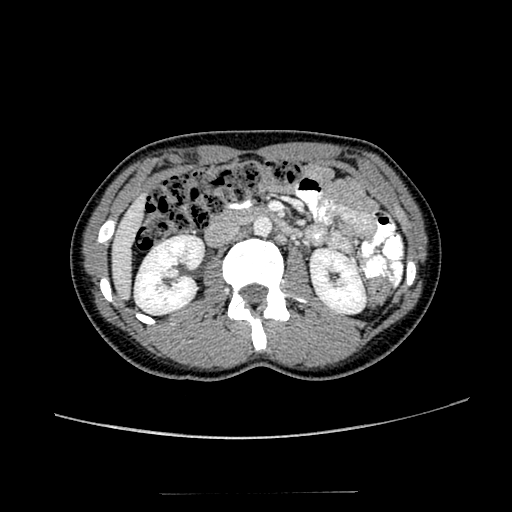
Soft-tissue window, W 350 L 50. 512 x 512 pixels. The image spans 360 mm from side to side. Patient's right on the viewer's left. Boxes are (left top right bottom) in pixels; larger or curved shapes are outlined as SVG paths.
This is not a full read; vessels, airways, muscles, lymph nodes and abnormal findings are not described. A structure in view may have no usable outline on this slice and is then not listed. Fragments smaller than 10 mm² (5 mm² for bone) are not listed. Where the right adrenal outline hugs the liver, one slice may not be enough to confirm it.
Transverse CT slice, female, 16 years old, IV and oral contrast given.
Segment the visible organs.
| Structure | Location |
|---|---|
| Liver | outline M143 192L145 197L141 223L129 249V291L128 298L125 301L118 293L114 282L112 247L122 218Z; 8.7 cm² |
| Large intestine | outline M236 158L257 161L301 159L307 163L293 187L273 189L248 199L232 201L195 233L173 234L158 241L145 254L134 252L133 244L142 225L148 194L159 182L192 168Z; outline M375 278L389 279L395 290L378 305L371 308L368 305L367 288L370 280Z; 41.8 cm² |
| Right kidney | outline M184 234L198 237L205 245L204 254L195 268L180 264L173 267L180 276L191 277L197 290L191 300L179 309L163 315H151L134 301L133 288L140 265L154 247L170 237Z; 20.2 cm² |
| Duodenum | outline M255 208H260L267 211L292 231L290 233L285 232L266 215H257L247 223H238L227 216V213L231 210L237 211Z; 2.8 cm² |
| Small intestine | (228 199 255 207); outline M313 164L331 168L333 179L344 176L357 179L366 194L392 216L403 244L400 260L403 270L397 286L386 275L365 277L356 245L353 253H346L327 244L317 246L306 237L304 228L312 222V214L291 192L305 174L306 167Z; 37.2 cm² |
| Spinal canal | outline M251 283L262 284L265 287V295L263 299L259 302H250L243 295V288Z |
| Left kidney | outline M320 247L334 249L347 256L354 263L366 297L365 307L361 311L354 314L341 313L329 307L317 296L310 276L309 259L311 254Z; 14.0 cm² |
| Bones | outline M108 221L113 222V232L108 239L101 242L98 239L100 229Z; (100 279 112 300); (136 313 154 324); outline M249 239L271 242L281 255L283 261L281 278L283 281L279 284V290L289 314L286 320H275L264 315L268 303L266 299L268 288L263 284L251 282L235 290L224 279L222 266L225 257L237 243Z; outline M235 292L241 297L244 303V307L249 310L251 316L254 319H258L261 323L266 336V346L263 349L257 350L255 348L251 338V324L247 320H235L227 314L228 307Z; (406 262 415 284) |
| Skin surface | outline M215 130H304L358 138L386 152L417 187L439 231V278L425 313L390 353L364 369L335 379H299L256 367L225 379L197 381L148 373L124 359L98 333L82 308L70 270L72 235L86 203L110 172L137 149L172 136Z |